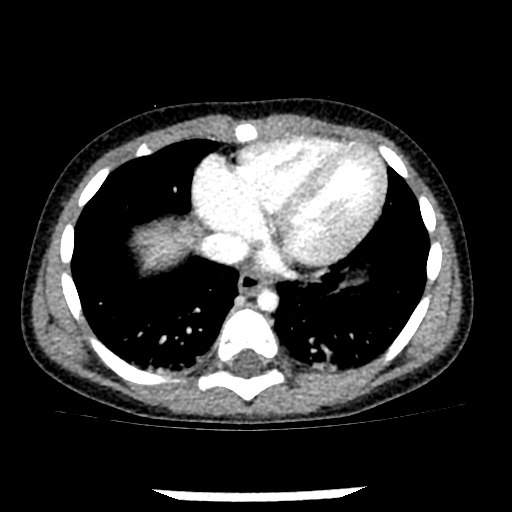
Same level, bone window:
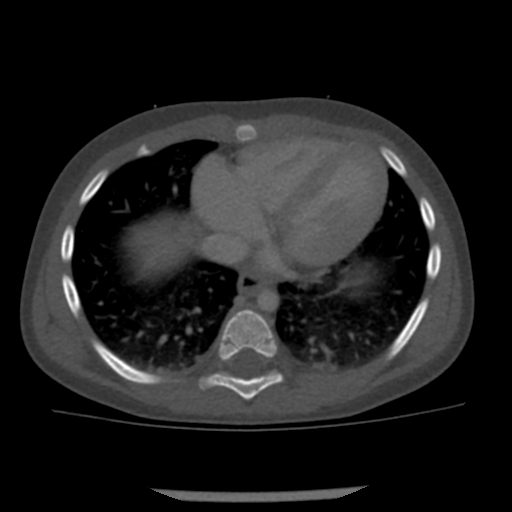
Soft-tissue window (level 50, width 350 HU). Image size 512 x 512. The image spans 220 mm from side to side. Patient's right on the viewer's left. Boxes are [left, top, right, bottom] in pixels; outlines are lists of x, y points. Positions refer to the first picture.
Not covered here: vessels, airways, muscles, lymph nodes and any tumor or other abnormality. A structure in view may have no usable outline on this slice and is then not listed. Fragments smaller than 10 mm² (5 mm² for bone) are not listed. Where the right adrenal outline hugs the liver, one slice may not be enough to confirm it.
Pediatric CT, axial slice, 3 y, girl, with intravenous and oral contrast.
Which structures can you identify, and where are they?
[{"structure": "right lung", "location": ["outline 190,140 206,140 216,146 191,167 184,202 178,202 178,185 174,182 171,197 163,205 133,218 121,228 114,250 118,272 127,286 134,286 147,294 151,290 156,292 177,277 181,285 183,279 189,281 190,272 194,271 198,277 207,274 209,272 205,269 194,267 198,262 210,262 236,272 231,304 205,349 201,349 199,343 192,346 189,340 201,334 204,327 215,320 207,318 201,324 198,318 202,309 199,305 176,307 176,294 181,300 190,294 188,289 177,286 167,294 165,301 160,300 151,306 152,312 164,307 160,316 144,317 137,330 129,329 116,343 104,341 86,315 72,272 78,221 111,174 129,162 with a hole 124,199 128,201 131,212 128,215 114,214 113,209 124,207"]},
{"structure": "left lung", "location": ["outline 285,302 291,303 303,312 303,315 297,320 299,324 296,325 293,323 296,318 289,311 287,313 286,320 290,323 283,328 286,331 288,330 291,334 295,331 300,332 303,339 299,343 283,340 276,328 276,316 280,307", "[345, 304, 370, 321]", "outline 390,170 403,181 417,203 427,235 427,256 425,279 413,308 406,317 400,318 394,307 390,307 388,311 394,322 388,323 380,331 372,328 371,325 375,322 371,316 383,313 382,299 378,298 383,292 402,293 400,289 388,287 387,278 394,263 403,256 392,254 383,260 363,252 365,240 382,218 384,207 393,204 388,198"]},
{"structure": "heart", "location": ["outline 290,134 341,137 369,144 379,151 386,171 386,193 368,232 344,257 299,279 281,279 244,265 204,257 201,253 204,230 191,204 192,176 197,166 217,149"]},
{"structure": "esophagus", "location": ["outline 244,271 249,271 263,278 266,278 269,281 269,286 252,298 243,295 239,291 239,277 240,274"]},
{"structure": "liver", "location": ["outline 176,213 192,215 201,228 202,233 197,250 171,269 142,277 138,273 128,246 128,239 133,229 144,222"]},
{"structure": "bone", "location": ["[60, 225, 73, 262]", "[61, 273, 80, 318]", "[79, 169, 107, 205]", "outline 93,339 127,364 138,370 160,376 165,381 161,381 154,384 140,384 125,379 114,371 101,358 92,345 91,341", "outline 274,370 282,375 283,380 279,383 268,386 250,399 244,399 233,390 223,386 212,386 201,389 198,384 199,380 202,377 206,377 219,372 225,372 234,377 249,379 265,375", "outline 245,309 256,312 267,322 277,347 276,352 271,357 266,357 250,347 245,347 229,359 222,360 218,350 224,327 227,321 236,312", "[236, 124, 256, 141]", "[380, 146, 407, 176]", "outline 424,298 427,298 429,300 428,306 416,330 407,343 393,357 390,359 386,359 387,354 394,341 408,322 414,310", "[420, 197, 435, 231]", "[427, 243, 442, 279]"]},
{"structure": "body surface (skin)", "location": ["outline 278,98 326,99 372,112 403,131 434,164 459,213 472,278 471,324 455,358 422,386 367,411 336,419 263,425 188,423 139,417 91,400 49,375 35,361 24,340 21,296 40,215 68,163 103,132 150,110 184,103"]}]